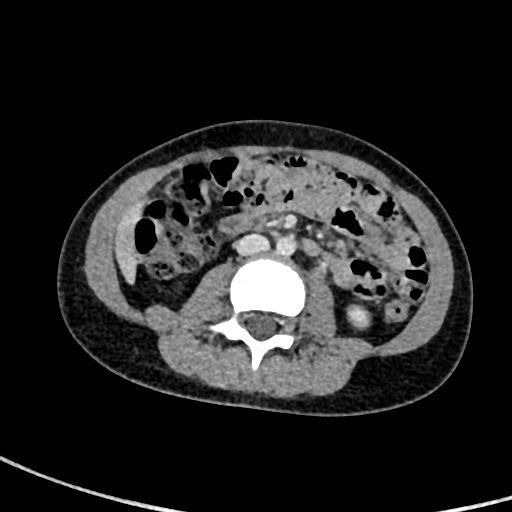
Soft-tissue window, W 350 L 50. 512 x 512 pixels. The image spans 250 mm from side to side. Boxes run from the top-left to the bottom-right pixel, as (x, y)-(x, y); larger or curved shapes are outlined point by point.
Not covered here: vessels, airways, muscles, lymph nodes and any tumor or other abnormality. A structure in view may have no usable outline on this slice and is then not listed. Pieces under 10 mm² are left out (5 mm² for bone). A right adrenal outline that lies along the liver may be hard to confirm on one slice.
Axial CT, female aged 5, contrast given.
Outlined structures:
- Liver: outline (141, 199) (144, 199) (144, 203) (133, 223) (131, 232) (135, 269) (133, 281) (129, 283) (125, 279) (117, 261) (115, 240) (117, 229) (122, 217) (135, 203); area 3.0 cm²
- Large bowel: outline (266, 154) (278, 154) (282, 160) (246, 202) (225, 207) (220, 200) (223, 189) (209, 185) (211, 206) (203, 215) (192, 219) (192, 226) (196, 234) (207, 233) (217, 240) (215, 256) (192, 272) (183, 272) (166, 280) (152, 277) (137, 258) (134, 228) (144, 215) (146, 204) (153, 198) (165, 196) (164, 187) (179, 176) (180, 167) (221, 156) (255, 158); (384, 299)-(410, 323); area 23.1 cm²
- Small bowel: outline (290, 155) (308, 158) (346, 172) (361, 182) (376, 185) (397, 203) (427, 255) (425, 268) (428, 280) (419, 301) (412, 303) (394, 291) (377, 299) (366, 299) (337, 285) (325, 261) (319, 255) (304, 250) (303, 238) (313, 240) (342, 259) (363, 258) (376, 262) (379, 258) (357, 239) (301, 213) (271, 212) (233, 237) (223, 235) (218, 222) (239, 212); area 32.8 cm²
- Left kidney: (347, 305)-(370, 329); area 1.1 cm²
- Bone: outline (232, 318) (235, 318) (239, 326) (257, 341) (265, 341) (275, 335) (281, 334) (291, 336) (293, 340) (288, 348) (274, 346) (268, 349) (261, 357) (258, 366) (254, 369) (252, 367) (252, 352) (250, 347) (242, 339) (230, 339) (221, 331) (217, 331) (212, 328) (213, 326) (227, 322); outline (262, 260) (288, 267) (301, 280) (304, 290) (303, 306) (295, 315) (290, 316) (262, 309) (238, 312) (234, 310) (230, 295) (233, 278) (241, 267)
- Body surface (skin): outline (250, 119) (303, 122) (357, 136) (409, 168) (446, 210) (469, 262) (473, 289) (472, 318) (467, 342) (456, 367) (428, 395) (387, 411) (340, 417) (218, 405) (170, 395) (129, 381) (96, 362) (72, 337) (60, 311) (57, 270) (64, 237) (85, 200) (125, 163) (163, 142) (208, 125)